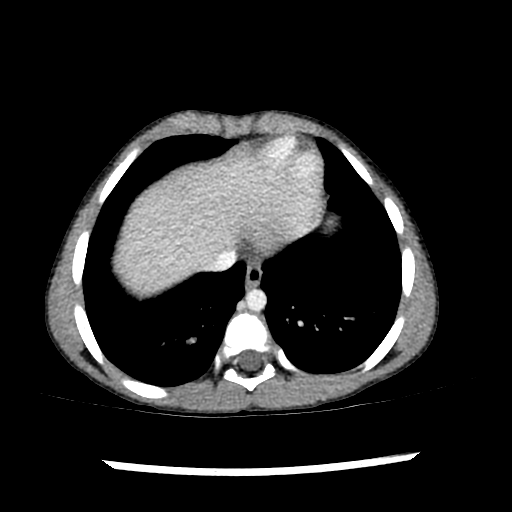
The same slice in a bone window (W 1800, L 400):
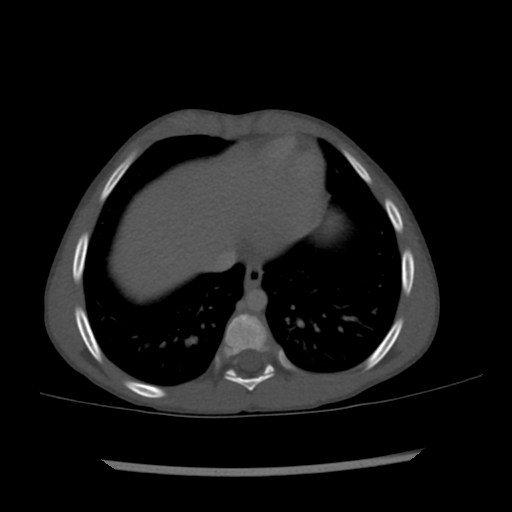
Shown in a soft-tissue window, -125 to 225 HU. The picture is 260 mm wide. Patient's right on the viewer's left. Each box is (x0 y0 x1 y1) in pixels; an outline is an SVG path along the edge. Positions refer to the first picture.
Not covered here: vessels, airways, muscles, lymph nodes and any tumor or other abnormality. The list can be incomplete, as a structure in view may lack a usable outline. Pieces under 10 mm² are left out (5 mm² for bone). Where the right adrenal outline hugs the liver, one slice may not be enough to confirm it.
CT, axial slice, female aged 5, with intravenous contrast.
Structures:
| Organ or tissue | Where |
|---|---|
| Right lung | outline M187 134L218 136L233 143L217 155L170 169L135 195L115 236L109 257L110 272L121 289L138 302L156 298L199 273L223 272L238 262L245 266V275L243 295L235 304L209 367L195 379L164 386L137 379L106 357L88 319L82 277L88 243L98 215L125 172L154 142Z; 46.8 cm² |
| Liver | outline M242 141L255 146L259 163L288 188L311 194L322 187L325 211L333 212L339 218L334 229L325 233L318 224L287 241L273 229L259 228L232 248L219 253L203 269L170 287L148 297L133 294L115 273L113 256L120 231L134 202L172 171L215 160Z; 45.8 cm² |
| Spinal canal | (240 350 261 369) |
| Esophagus | (246 262 260 289) |
| Heart | (250 230 283 256); outline M281 136H300L314 143L322 166L321 181L316 190L301 191L291 187L273 174L259 159L258 148L260 145L266 140Z; 8.7 cm² |
| Left lung | outline M319 138L344 156L381 204L395 232L401 258V291L389 329L364 360L333 373L307 371L286 356L266 321L268 297L261 287L262 267L267 260L308 237L330 240L344 228L343 217L329 205L330 194L325 186L326 165L318 145Z; 49.7 cm² |
| Bones | (72 232 88 283); outline M76 306H79L83 310L87 318L95 341L101 353V362L98 361L92 355L81 338L74 315V310Z; outline M134 150H136V153L131 162L109 193L102 201H100V194L105 183L114 170Z; outline M125 380L155 386L163 390L165 392V395L159 398H148L141 396L126 387L124 384Z; (224 314 267 356); outline M268 364H270L274 369L273 375L258 383L251 390H249L241 384L230 381L224 377L225 373L229 369H232L238 376L242 378H254L261 375Z; (278 350 294 368); outline M343 149L351 154L365 168L371 178V183L367 182L358 173L344 154Z; outline M399 318L403 319V324L399 335L392 346L376 364L369 369H365L366 361L379 346L392 326Z; (384 198 403 233); (402 249 414 295) |
| Skin surface | outline M185 110L224 114L282 110L304 114L340 133L388 177L419 228L437 285L435 331L426 349L414 362L349 398L318 407L285 412L185 415L124 400L86 377L61 355L46 326V286L64 234L80 202L105 166L134 135L159 118Z |